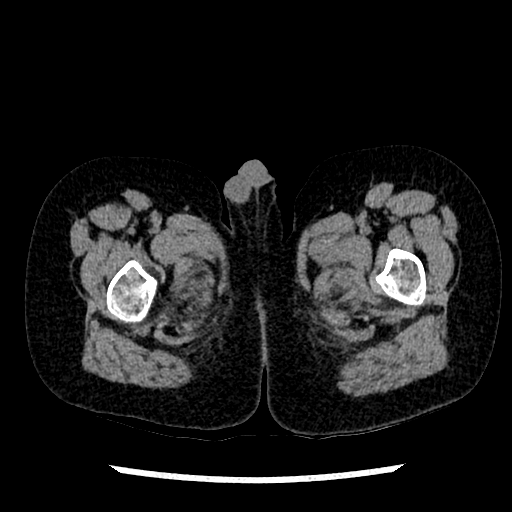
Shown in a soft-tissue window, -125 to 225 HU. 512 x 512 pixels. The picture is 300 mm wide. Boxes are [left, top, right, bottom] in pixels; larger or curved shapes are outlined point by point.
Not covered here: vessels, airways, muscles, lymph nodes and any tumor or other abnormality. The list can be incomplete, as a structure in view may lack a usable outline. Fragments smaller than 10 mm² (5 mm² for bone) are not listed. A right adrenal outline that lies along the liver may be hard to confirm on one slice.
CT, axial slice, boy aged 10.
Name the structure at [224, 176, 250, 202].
Gonad.
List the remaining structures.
- Bone: [106, 260, 155, 321]; [376, 249, 425, 303]
- Body surface (skin): outline 386,145 418,146 454,163 480,192 497,233 501,256 501,304 497,332 481,375 459,401 416,419 366,433 306,437 286,430 264,409 238,425 215,431 176,429 91,413 59,398 41,379 32,361 26,336 26,262 40,208 53,187 67,173 96,158 146,156 182,162 220,183 245,164 257,162 271,175 279,201 287,208 323,161 337,154